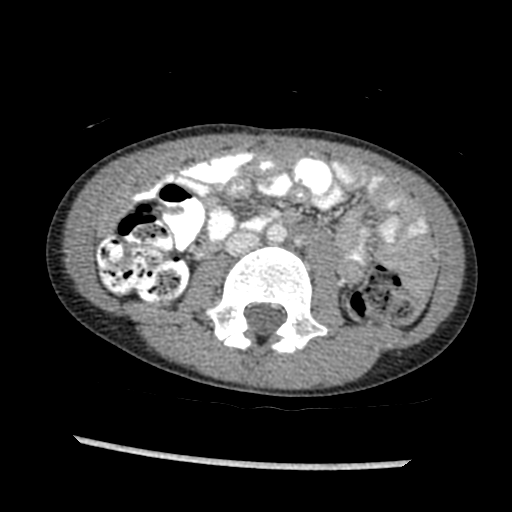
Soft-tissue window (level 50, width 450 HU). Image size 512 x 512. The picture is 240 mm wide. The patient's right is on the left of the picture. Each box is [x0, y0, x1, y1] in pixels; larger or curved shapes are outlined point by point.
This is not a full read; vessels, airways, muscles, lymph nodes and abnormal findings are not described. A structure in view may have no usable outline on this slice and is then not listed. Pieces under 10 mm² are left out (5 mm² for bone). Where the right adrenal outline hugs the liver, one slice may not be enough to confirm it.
Pediatric CT, axial slice, 5-year-old boy.
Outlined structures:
Small intestine at outline 237,154 334,157 365,164 391,177 419,202 435,235 439,261 433,291 423,297 415,294 396,268 379,260 358,282 345,281 340,275 334,240 322,226 309,220 274,221 258,230 236,229 214,254 195,260 180,248 156,204 130,199 133,192 148,182 174,170 195,162. The large intestine is at outline 138,205 149,206 161,215 187,266 183,290 170,307 116,295 104,286 96,272 95,256 105,235 124,213; outline 379,263 396,269 404,286 415,296 425,299 417,315 406,324 399,326 356,325 346,317 343,311 341,294 347,288 357,286 370,269. Bones: outline 274,246 291,252 306,268 311,286 309,313 327,331 324,335 310,338 292,352 279,352 272,346 282,338 276,332 287,319 285,308 279,303 250,302 243,309 247,328 242,333 250,344 245,348 225,345 215,334 215,323 207,311 221,301 226,278 238,262 254,252. Skin surface: outline 215,123 311,128 346,134 393,152 431,176 461,213 476,257 477,282 473,304 451,343 422,366 375,387 328,397 284,398 213,387 170,373 120,349 79,322 58,297 46,260 50,224 66,192 92,165 125,146 171,130.